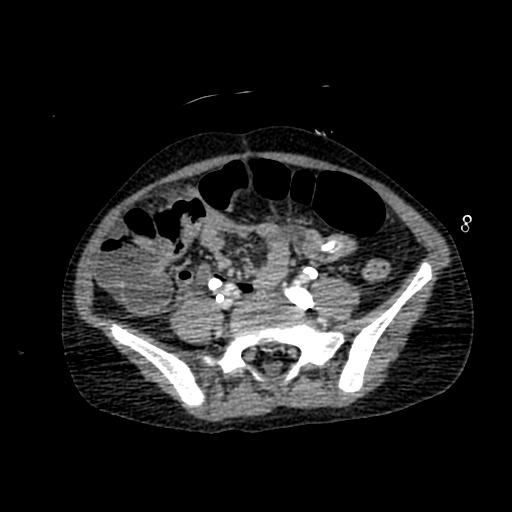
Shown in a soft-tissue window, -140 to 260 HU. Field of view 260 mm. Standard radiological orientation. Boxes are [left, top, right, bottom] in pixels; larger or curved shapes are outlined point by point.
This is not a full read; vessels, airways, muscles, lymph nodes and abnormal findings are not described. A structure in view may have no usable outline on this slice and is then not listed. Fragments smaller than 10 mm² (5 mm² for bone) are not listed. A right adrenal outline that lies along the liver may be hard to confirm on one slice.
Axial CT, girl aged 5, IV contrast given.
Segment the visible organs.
Large intestine at outline 249,155 270,156 316,170 339,169 357,174 371,184 389,206 391,219 388,226 377,238 361,242 340,235 287,206 266,206 237,212 208,211 203,215 189,248 167,268 173,296 163,311 137,313 115,301 102,288 92,272 92,255 104,232 126,206 162,184 196,176 234,158; [362, 257, 391, 281]; 52.5 cm². Small intestine: outline 214,216 239,223 300,226 340,236 354,242 358,249 328,265 299,266 277,283 240,297 233,297 220,279 211,275 199,283 187,300 177,305 178,285 169,268 188,255 204,221; 23.7 cm². The bones are at outline 114,325 173,355 183,362 189,369 195,384 202,393 202,401 197,405 190,405 183,401 174,385 157,366 140,352 121,343 114,337 111,329; outline 303,324 319,333 339,332 343,336 343,341 321,365 311,362 302,364 296,374 287,379 290,370 300,358 301,350 296,345 279,341 272,336 262,336 255,343 246,346 240,354 244,363 241,367 225,372 219,363 231,343 240,336 235,334 249,332 257,337 260,332 269,328 283,329; outline 424,263 430,267 431,278 400,306 380,334 366,364 359,389 352,392 344,391 339,387 339,381 348,361 354,340 372,320 378,318 396,302. Skin surface at outline 268,126 304,128 332,138 404,188 447,229 459,253 473,303 473,338 459,376 444,391 398,411 268,431 181,431 125,419 91,405 80,394 70,374 60,327 64,278 82,235 128,178 169,144 204,132 240,133.